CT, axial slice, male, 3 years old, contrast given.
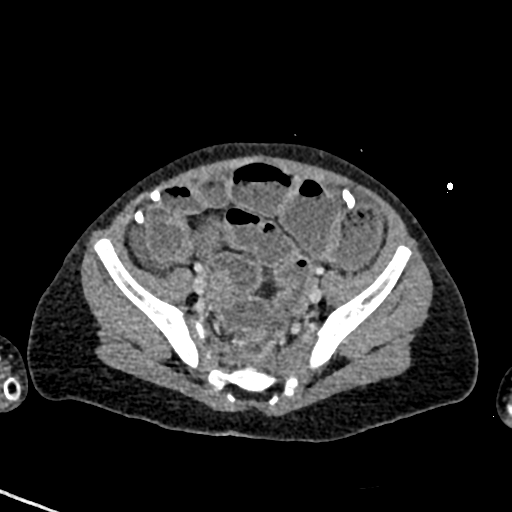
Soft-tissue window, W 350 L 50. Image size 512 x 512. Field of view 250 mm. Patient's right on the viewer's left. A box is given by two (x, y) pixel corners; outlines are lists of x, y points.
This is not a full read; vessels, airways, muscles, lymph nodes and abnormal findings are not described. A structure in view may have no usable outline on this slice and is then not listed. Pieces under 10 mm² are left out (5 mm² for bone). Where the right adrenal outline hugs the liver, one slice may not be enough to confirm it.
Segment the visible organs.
[{"structure": "small intestine", "location": ["outline (135, 223) (139, 224) (142, 228) (144, 244) (148, 255) (154, 261) (160, 264) (160, 267) (148, 267) (144, 265) (132, 251) (129, 236) (130, 229) (132, 225)"]},
{"structure": "large intestine", "location": ["outline (254, 160) (270, 162) (296, 178) (311, 177) (333, 192) (344, 206) (371, 204) (383, 217) (381, 241) (364, 265) (346, 270) (323, 261) (314, 264) (307, 293) (273, 345) (233, 337) (213, 309) (202, 261) (198, 257) (167, 263) (157, 261) (150, 254) (145, 237) (145, 212) (156, 203) (160, 188) (190, 182) (204, 175) (223, 175) (237, 164)"]},
{"structure": "rectum", "location": ["(238, 341)-(270, 364)"]},
{"structure": "bones", "location": ["outline (102, 239) (109, 241) (123, 267) (140, 286) (159, 300) (175, 307) (181, 313) (197, 352) (197, 363) (194, 366) (181, 358) (163, 332) (116, 284) (95, 249) (97, 242)", "(209, 369)-(272, 389)", "(286, 379)-(296, 394)", "outline (401, 246) (408, 249) (410, 253) (390, 291) (376, 308) (338, 344) (324, 362) (313, 366) (310, 362) (312, 352) (318, 340) (319, 331) (328, 317) (368, 288) (386, 268)"]},
{"structure": "skin surface", "location": ["outline (224, 142) (289, 142) (319, 148) (358, 166) (405, 204) (451, 275) (471, 325) (477, 348) (477, 379) (462, 399) (356, 435) (316, 442) (175, 431) (85, 403) (36, 394) (12, 409) (1, 411) (1, 338) (18, 342) (26, 336) (44, 291) (80, 235) (116, 198) (147, 174) (183, 154)", "outline (510, 372) (510, 376) (505, 381) (499, 395) (500, 406) (503, 412) (510, 419) (510, 425) (505, 422) (500, 416) (496, 405) (496, 394) (498, 391) (498, 387) (502, 379)"]}]